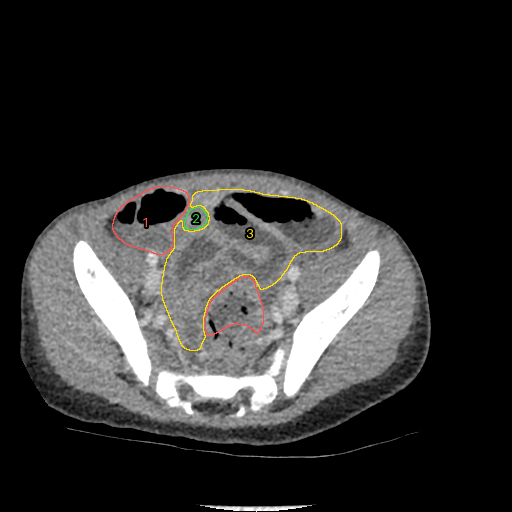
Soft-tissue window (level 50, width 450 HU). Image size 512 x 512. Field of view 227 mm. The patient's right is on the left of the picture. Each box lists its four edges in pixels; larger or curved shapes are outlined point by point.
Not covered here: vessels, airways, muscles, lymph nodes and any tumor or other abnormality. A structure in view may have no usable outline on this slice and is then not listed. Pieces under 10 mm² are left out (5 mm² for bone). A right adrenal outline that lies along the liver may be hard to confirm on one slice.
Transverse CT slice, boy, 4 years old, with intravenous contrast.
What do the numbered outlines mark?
1: large intestine
2: urinary bladder
3: small intestine
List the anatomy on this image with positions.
- Small intestine: outline (218, 189) (243, 189) (307, 200) (340, 221) (341, 238) (329, 249) (298, 253) (281, 277) (266, 288) (260, 289) (249, 274) (240, 275) (223, 286) (209, 299) (205, 308) (205, 337) (200, 348) (189, 350) (181, 345) (162, 300) (163, 270) (174, 247) (177, 223) (181, 220) (183, 228) (189, 231) (201, 229) (208, 223) (208, 213) (202, 206) (190, 206) (192, 195) (197, 191)
- Large intestine: outline (156, 186) (178, 188) (185, 191) (189, 197) (185, 211) (172, 228) (172, 246) (163, 254) (128, 245) (119, 239) (112, 229) (114, 216) (123, 204); outline (244, 276) (248, 276) (254, 281) (261, 301) (263, 309) (261, 328) (256, 333) (246, 325) (235, 323) (212, 335) (208, 335) (205, 330) (205, 316) (210, 301) (229, 284)
- Urinary bladder: left=184, top=207, right=207, bottom=229
- Rectum: outline (236, 325) (243, 326) (250, 330) (254, 339) (254, 348) (250, 357) (244, 363) (237, 367) (232, 367) (213, 359) (204, 349) (203, 344) (208, 338) (221, 333) (231, 326)
- Skeleton: outline (80, 241) (87, 243) (133, 307) (151, 365) (146, 385) (138, 378) (120, 344) (89, 304) (79, 286) (74, 271) (73, 253); outline (279, 349) (284, 352) (282, 363) (278, 373) (272, 376) (277, 393) (271, 401) (264, 403) (256, 410) (252, 409) (251, 398) (254, 389) (251, 386) (242, 387) (234, 395) (225, 399) (221, 397) (203, 397) (190, 384) (179, 379) (176, 382) (175, 390) (181, 402) (190, 403) (193, 412) (190, 414) (180, 405) (171, 406) (156, 391) (158, 375) (162, 371) (183, 376) (204, 374) (224, 375) (234, 378) (261, 376) (270, 369) (274, 361) (274, 355); left=237, top=408, right=243, bottom=416; outline (375, 250) (380, 262) (374, 286) (366, 300) (323, 350) (296, 392) (287, 395) (283, 383) (296, 328) (307, 313) (344, 283) (368, 252)
- Outer skin contour: outline (208, 169) (260, 170) (289, 176) (335, 196) (383, 222) (398, 234) (420, 269) (430, 324) (424, 361) (405, 387) (330, 429) (294, 443) (266, 447) (204, 443) (87, 423) (62, 413) (48, 402) (26, 366) (20, 344) (22, 273) (38, 236) (55, 218) (77, 205) (177, 174)